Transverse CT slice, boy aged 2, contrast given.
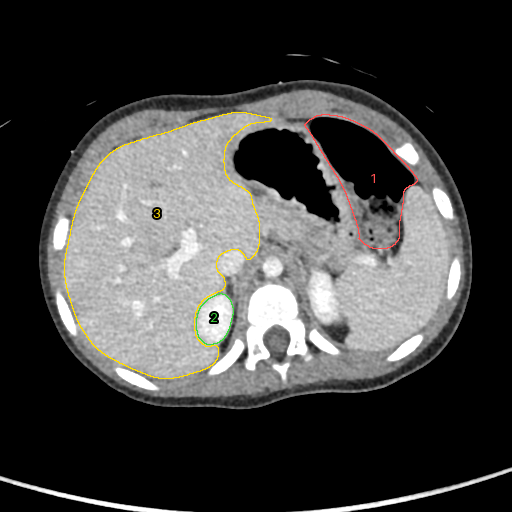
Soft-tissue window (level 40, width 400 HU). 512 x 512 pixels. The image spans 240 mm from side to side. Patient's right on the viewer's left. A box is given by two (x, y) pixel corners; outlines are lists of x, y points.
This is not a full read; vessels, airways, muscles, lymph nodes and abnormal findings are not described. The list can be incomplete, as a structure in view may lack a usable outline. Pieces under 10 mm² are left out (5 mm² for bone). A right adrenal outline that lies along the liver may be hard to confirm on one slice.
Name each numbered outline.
1: large intestine
2: right kidney
3: liver
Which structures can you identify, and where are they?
Spinal canal: (264, 327)-(290, 356)
Liver: outline (231, 112) (271, 118) (270, 121) (251, 123) (235, 134) (225, 147) (223, 160) (229, 179) (251, 195) (259, 221) (258, 248) (250, 259) (237, 249) (228, 250) (218, 257) (216, 267) (224, 277) (225, 286) (205, 298) (195, 313) (197, 338) (206, 346) (218, 347) (215, 362) (205, 369) (179, 377) (153, 377) (98, 350) (76, 319) (64, 277) (64, 259) (74, 213) (95, 169) (116, 148)
Spleen: outline (413, 186) (421, 188) (428, 196) (445, 236) (448, 266) (438, 304) (419, 329) (390, 347) (348, 347) (344, 338) (349, 324) (336, 288) (337, 279) (353, 264) (382, 267) (397, 256) (405, 235) (405, 195)
Stomach: outline (270, 122) (293, 124) (303, 129) (315, 144) (343, 192) (355, 226) (355, 241) (349, 249) (334, 252) (315, 246) (306, 236) (306, 220) (301, 215) (237, 183) (228, 175) (225, 156) (232, 139) (248, 126)
Pancreas: (254, 199)-(305, 241)
Large intestine: outline (321, 114) (342, 116) (369, 128) (416, 176) (417, 181) (403, 192) (399, 238) (392, 246) (372, 248) (358, 238) (358, 228) (346, 194) (304, 125)
Right adrenal gland: (231, 275)-(237, 303)
Right kidney: (196, 293)-(233, 344)
Left kidney: (307, 268)-(342, 325)
Bones: (53, 218)-(68, 249); (57, 293)-(76, 334); (116, 368)-(156, 389); outline (237, 339) (240, 340) (243, 344) (243, 348) (239, 355) (226, 369) (219, 373) (211, 374) (209, 372) (212, 367) (231, 349) (234, 342); outline (267, 284) (280, 285) (288, 289) (293, 295) (297, 304) (295, 317) (304, 327) (306, 351) (303, 355) (299, 353) (289, 355) (287, 349) (290, 343) (290, 333) (283, 326) (275, 323) (262, 335) (263, 344) (269, 356) (265, 359) (259, 359) (252, 370) (246, 367) (249, 356) (246, 333) (251, 325) (248, 320) (248, 306) (253, 293); (273, 363)-(288, 378); (309, 329)-(338, 354); (388, 335)-(422, 360); (396, 143)-(418, 163); (433, 188)-(452, 218); (447, 259)-(460, 298)
Skin surface: outline (290, 80) (341, 82) (374, 94) (413, 124) (443, 161) (461, 197) (471, 238) (471, 285) (455, 332) (428, 363) (398, 381) (370, 391) (319, 392) (247, 409) (166, 407) (121, 393) (95, 375) (70, 350) (54, 324) (42, 290) (38, 265) (40, 230) (48, 201) (66, 161) (80, 139) (103, 116) (131, 102) (162, 94) (219, 95)